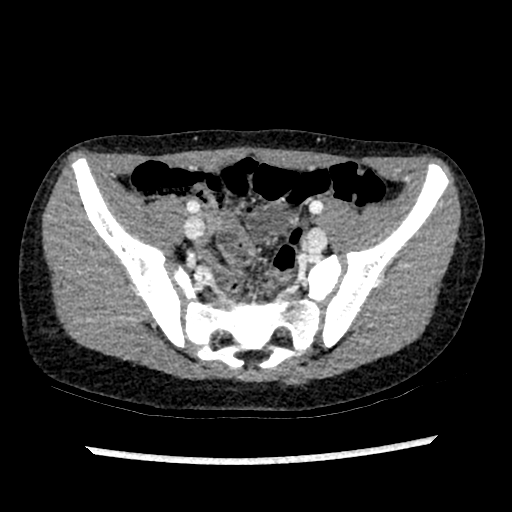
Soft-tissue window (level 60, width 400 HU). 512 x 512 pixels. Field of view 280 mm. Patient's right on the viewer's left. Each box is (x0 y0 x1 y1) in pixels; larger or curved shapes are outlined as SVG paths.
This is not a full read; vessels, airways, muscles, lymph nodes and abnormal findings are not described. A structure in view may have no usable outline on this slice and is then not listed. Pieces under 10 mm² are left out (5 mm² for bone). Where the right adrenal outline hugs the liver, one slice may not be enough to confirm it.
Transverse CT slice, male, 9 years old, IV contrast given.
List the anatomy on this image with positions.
| Structure | Location |
|---|---|
| Large intestine | outline M152 158L191 170L205 168L215 172L223 187V200L214 206L207 207L192 198H160L139 195L129 183L130 172L138 163Z; (214 264 245 295); outline M297 225H302L304 229L297 242V260L295 271L292 277L285 284L277 288H270L266 285V279L274 249L285 238L289 231Z; (328 160 388 206) |
| Small intestine | outline M249 155L283 168H324L329 179L328 189L312 198L299 217L284 230L263 241L250 264L234 266L227 262L203 261L199 250L205 231L202 209L214 208L225 201L226 191L220 170Z |
| Bones | outline M80 158L85 159L107 209L115 220L133 238L163 254V266L180 301L179 319L184 336L182 347L174 344L164 333L137 293L126 267L89 220L72 167Z; outline M180 267L187 274L190 280L195 295L194 298H188L183 289L174 278V273Z; outline M286 297L313 302L319 310L318 328L309 346L299 355H292L271 368H263L260 364L269 359L273 347L297 351L291 332L284 325L276 327L260 348H240L235 351L233 356L243 362L236 368L220 359H202L197 353L203 345L187 337L185 315L192 301L230 311L233 306L240 304L265 305Z with a hole M218 328L229 331L240 345L213 352L207 343L209 335Z; (307 254 341 301); outline M430 164L441 168L448 179L447 185L424 222L384 266L378 276L380 281L371 288L348 328L334 344L326 346L322 335L325 313L347 271L346 255L376 246L400 226L417 201Z |
| Skin surface | outline M208 129H292L358 140L410 142L434 148L448 156L464 174L477 201L484 232V256L467 310L446 347L420 372L391 389L351 403L300 412L169 411L80 391L47 376L26 347L18 305L22 233L30 205L45 174L63 152L92 138Z |